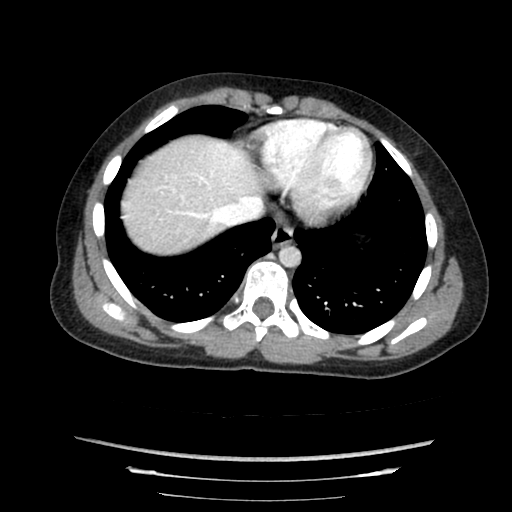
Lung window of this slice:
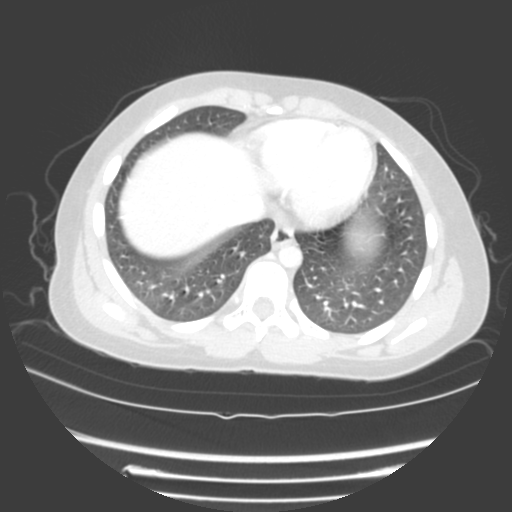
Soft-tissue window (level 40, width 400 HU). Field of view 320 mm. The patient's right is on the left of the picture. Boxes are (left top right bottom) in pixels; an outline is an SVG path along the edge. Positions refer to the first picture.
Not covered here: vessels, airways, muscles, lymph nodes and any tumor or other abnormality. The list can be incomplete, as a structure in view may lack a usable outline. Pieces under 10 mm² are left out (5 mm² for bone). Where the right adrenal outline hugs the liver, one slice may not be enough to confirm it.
Transverse CT slice, girl aged 10, IV and oral contrast given.
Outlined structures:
| Organ or tissue | Where |
|---|---|
| Spinal canal | outline M259 298H266L271 301L273 309L268 316L260 317L254 312L253 305L255 301Z |
| Right lung | outline M203 106L234 110L242 115V121L223 134L188 131L166 137L141 153L125 177L117 202V219L126 240L145 256L178 260L185 269L199 262L243 227L269 221L273 228L269 249L247 265L236 288L216 310L195 319H169L156 313L141 291L130 285L114 264L108 250L106 197L127 157L143 138L177 116Z; 43.2 cm² |
| Left lung | outline M379 147L408 178L421 206L425 231L423 264L407 298L389 318L356 333L332 331L313 321L303 311L294 291V276L303 259L299 240L304 233L310 232L336 238L344 230L347 247L354 257L367 259L374 254L383 234L370 215L368 200Z; 51.4 cm² |
| Heart | outline M289 118H319L350 124L363 132L373 147L375 163L365 190L352 207L322 227L301 225L282 212L266 189L250 154L248 141L254 130Z; 41.0 cm² |
| Esophagus | outline M279 226H285L289 230L292 235V240L288 243L275 246L273 244L272 237L275 230Z; 1.3 cm² |
| Liver | outline M186 136L219 139L244 148L264 190L258 204L233 213L223 229L203 241L174 253H154L137 244L130 235L122 214L123 199L143 163L171 142Z; 46.3 cm² |
| Bones | outline M97 203L100 204L103 208V232L101 235H97L93 228L92 215L94 206Z; outline M116 156H119L120 158V164L117 172L108 183H104L103 175L105 169L110 161Z; outline M104 260L108 261L111 264L128 290L135 306L134 307L130 305L120 295L110 281L104 269Z; (103 304 123 319); outline M171 106L175 107L177 111L170 118L148 131L145 130L146 126L155 117Z; outline M206 318L211 319L202 328L194 332H179L172 327L177 324L192 322Z; outline M260 262L277 264L285 272L287 288L284 308L298 327V333L293 337H288L275 324L266 326V332L259 340L256 339V326L249 321H244L233 329H229L224 325V318L234 312L243 301L248 272L255 264Z with a hole M261 295L269 297L274 304L273 313L262 321L252 311L253 302Z; (267 106 281 113); outline M293 299H295L300 311L311 322L327 332L328 336L326 338H317L306 334L303 331L297 316L290 308V302Z; outline M390 321H393L394 323L389 331L383 336L370 343H359V340L363 335Z; outline M383 139L389 143L408 163L411 171L410 174L407 173L395 160L383 144Z; outline M422 317L426 320V323L422 328L407 335L393 344L391 342L394 338L401 334L411 323Z; outline M428 266L431 270L430 278L425 289L417 298H415L413 292L418 278L422 271Z; outline M428 214L432 216L437 230V239L433 246L429 245L426 234V216Z |
| Skin surface | outline M212 72L297 78L341 86L381 104L429 144L461 190L487 265L485 312L477 328L465 340L406 373L379 379H357L249 369L225 371L147 365L90 347L62 327L52 310L50 288L56 264L58 213L75 171L106 128L136 101L170 82Z |